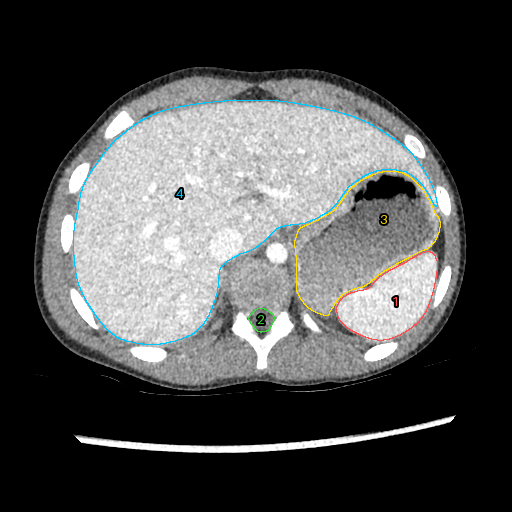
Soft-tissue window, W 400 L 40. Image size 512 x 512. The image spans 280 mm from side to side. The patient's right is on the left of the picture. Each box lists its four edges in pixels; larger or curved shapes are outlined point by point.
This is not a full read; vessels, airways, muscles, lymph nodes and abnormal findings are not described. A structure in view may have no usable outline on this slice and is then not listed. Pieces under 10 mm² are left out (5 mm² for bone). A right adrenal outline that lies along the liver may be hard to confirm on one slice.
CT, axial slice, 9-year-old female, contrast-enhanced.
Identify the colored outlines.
1: spleen
2: spinal canal
3: stomach
4: liver
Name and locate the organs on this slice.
Liver: outline (224, 100) (294, 102) (364, 120) (413, 154) (431, 182) (437, 205) (433, 204) (423, 186) (405, 171) (382, 169) (371, 172) (350, 185) (326, 213) (305, 223) (281, 226) (255, 248) (228, 260) (219, 270) (217, 293) (209, 315) (191, 335) (160, 344) (120, 339) (96, 317) (76, 278) (73, 230) (82, 186) (110, 144) (140, 120) (173, 107)
Spinal canal: left=248, top=308, right=274, bottom=332
Stomach: outline (382, 171) (402, 172) (423, 189) (440, 221) (437, 237) (427, 249) (390, 267) (366, 285) (344, 293) (328, 315) (317, 313) (303, 303) (296, 291) (294, 240) (297, 231) (332, 211) (357, 182)
Spleen: outline (425, 251) (435, 255) (437, 271) (428, 307) (416, 324) (400, 335) (377, 340) (350, 330) (339, 320) (336, 306) (343, 296) (367, 288) (383, 273)
Bones: left=60, top=215, right=74, bottom=251; left=69, top=163, right=89, bottom=192; outline (71, 289) (76, 290) (83, 298) (92, 313) (97, 328) (92, 327) (78, 313) (71, 300); outline (122, 111) (125, 111) (128, 114) (133, 123) (113, 137) (107, 138) (105, 136) (107, 127) (113, 119); left=130, top=346, right=166, bottom=362; outline (284, 311) (293, 326) (286, 335) (281, 337) (270, 348) (266, 357) (267, 366) (264, 368) (258, 368) (256, 366) (256, 351) (247, 340) (237, 335) (232, 329) (236, 316) (240, 312) (246, 315) (246, 319) (252, 326) (252, 332) (260, 339) (263, 339) (271, 332) (271, 326) (279, 314); left=304, top=314, right=318, bottom=331; left=364, top=342, right=397, bottom=361; left=405, top=135, right=424, bottom=158; outline (447, 266) (449, 266) (451, 271) (450, 281) (441, 301) (435, 306) (435, 289) (437, 287) (441, 273); left=435, top=186, right=450, bottom=215
Skin surface: outline (194, 67) (243, 71) (313, 69) (336, 74) (388, 100) (427, 136) (445, 162) (457, 188) (465, 228) (465, 264) (451, 313) (422, 350) (399, 365) (358, 382) (309, 386) (246, 383) (184, 391) (154, 385) (99, 365) (74, 353) (56, 338) (46, 324) (36, 298) (34, 251) (42, 205) (58, 166) (96, 119) (121, 96) (165, 74)